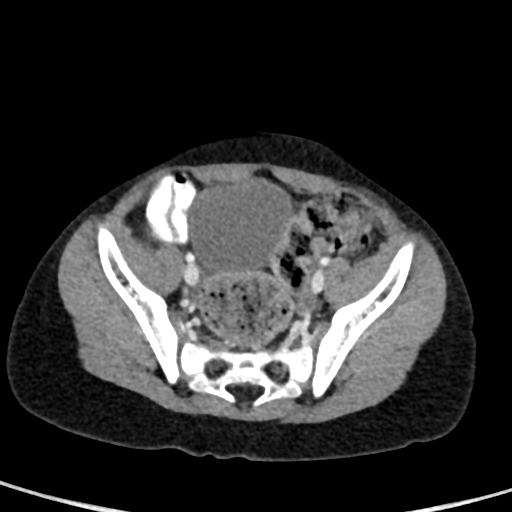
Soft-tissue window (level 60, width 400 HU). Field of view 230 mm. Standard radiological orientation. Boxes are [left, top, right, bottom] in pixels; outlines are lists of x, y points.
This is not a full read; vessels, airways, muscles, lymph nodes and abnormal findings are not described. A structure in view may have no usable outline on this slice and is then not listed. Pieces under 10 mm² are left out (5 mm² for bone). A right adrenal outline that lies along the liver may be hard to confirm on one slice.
Transverse CT slice, 5-year-old female, with contrast.
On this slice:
[{"structure": "small intestine", "location": ["outline 171,172 186,172 190,176 196,191 187,208 187,240 182,244 156,239 149,234 146,226 145,210 152,187 162,175"]},
{"structure": "large intestine", "location": ["outline 323,196 332,196 334,207 341,213 352,206 356,207 373,228 372,244 366,252 358,255 322,252 306,268 308,281 305,292 294,295 277,279 270,260 280,244 289,217 306,200"]},
{"structure": "urinary bladder", "location": ["outline 252,178 269,182 289,196 288,213 277,246 265,262 247,271 220,272 202,266 192,250 188,231 188,213 194,198 205,189"]},
{"structure": "rectum", "location": ["outline 253,271 272,276 285,289 293,300 293,312 286,328 264,345 239,347 219,337 205,324 198,308 198,289 204,278 217,273 241,274"]},
{"structure": "bones", "location": ["outline 100,228 106,229 113,236 124,261 141,284 157,294 166,305 167,318 177,336 178,376 172,383 168,380 133,312 104,272 98,247", "outline 186,343 202,347 215,354 264,352 270,356 283,348 293,352 309,346 312,356 311,371 305,381 296,383 300,390 298,394 293,394 294,391 291,389 287,396 270,399 257,405 254,403 265,392 263,385 249,380 232,381 224,386 233,397 233,401 229,401 190,386 194,376 186,373 181,364 182,349 with a hole 211,359 223,359 230,364 226,372 215,380 209,379 203,371 204,365 with a hole 272,359 282,361 290,370 290,379 284,386 276,385 260,369", "outline 409,243 412,245 411,261 398,295 361,333 324,391 316,396 312,381 317,354 320,343 332,324 334,314 341,307 366,296 384,277 398,251"]},
{"structure": "skin surface", "location": ["outline 238,130 294,134 333,148 406,201 443,241 469,294 477,346 471,398 459,422 446,434 392,451 342,459 288,462 220,459 175,451 133,449 82,437 36,417 16,399 2,368 2,354 25,286 56,237 86,206 131,172 199,138"]}]